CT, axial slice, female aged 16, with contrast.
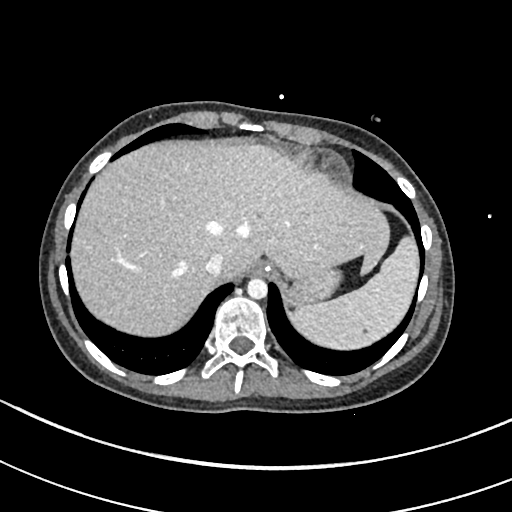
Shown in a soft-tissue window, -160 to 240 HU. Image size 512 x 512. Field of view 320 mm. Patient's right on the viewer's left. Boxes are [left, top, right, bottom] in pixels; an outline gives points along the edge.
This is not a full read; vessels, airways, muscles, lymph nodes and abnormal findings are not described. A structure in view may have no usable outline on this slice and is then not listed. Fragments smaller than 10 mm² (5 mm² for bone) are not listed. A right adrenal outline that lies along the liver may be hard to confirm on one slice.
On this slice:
[{"structure": "right lung", "location": ["outline 226,284 231,285 232,289 217,304 211,328 199,352 184,367 167,373 142,373 111,359 82,328 74,312 70,294 72,285 83,307 98,322 116,332 136,338 164,338 186,326 208,295", "outline 166,125 185,125 191,127 195,131 171,133 144,143 129,151 121,152 124,147 141,136 143,136 147,132"]},
{"structure": "liver", "location": ["outline 167,142 208,145 260,143 278,150 376,207 389,227 387,247 363,275 364,254 294,278 263,253 235,273 213,282 175,330 162,335 143,336 118,329 94,315 78,291 70,257 74,228 86,193 105,168 130,152"]},
{"structure": "spinal canal", "location": ["[231, 336, 251, 354]"]},
{"structure": "esophagus", "location": ["[252, 260, 276, 277]"]},
{"structure": "left lung", "location": ["outline 271,284 279,293 283,312 291,327 310,344 326,350 351,352 368,348 391,334 406,317 408,319 400,335 373,362 352,373 341,375 320,373 299,365 286,352 272,331 267,313 268,290", "outline 354,152 362,154 384,170 409,199 419,223 418,239 408,220 392,203 372,197 354,186 354,169 356,166"]},
{"structure": "heart", "location": ["outline 280,141 335,151 342,158 349,169 351,181 347,184 342,183 315,167 279,149 275,145"]},
{"structure": "stomach", "location": ["[286, 268, 343, 306]"]},
{"structure": "spleen", "location": ["outline 405,236 411,237 417,255 416,282 406,312 391,330 361,347 333,349 314,343 293,326 289,319 293,309 325,302 363,286 380,270 382,262"]},
{"structure": "bones", "location": ["[59, 265, 67, 293]", "[64, 204, 75, 228]", "outline 87,340 106,356 117,369 123,372 124,375 116,373 102,365 88,351 85,345 85,342", "[90, 152, 110, 173]", "outline 179,370 184,370 184,373 177,381 164,385 155,382 156,377 170,374", "outline 237,297 254,302 261,310 265,326 263,345 265,352 277,364 275,377 267,368 253,361 242,366 228,362 208,377 202,376 202,368 218,352 216,349 211,353 206,342 208,341 213,348 216,347 215,328 219,309 227,301 with a hole 241,334 251,339 255,346 247,353 238,355 228,347 228,343 234,336", "[234, 371, 242, 392]", "[240, 124, 262, 131]", "outline 305,371 310,371 335,378 339,381 339,383 334,386 324,386 318,384 313,382 306,375", "outline 403,334 407,334 407,337 399,351 385,363 375,368 374,366 382,360 385,354", "[397, 178, 414, 197]", "[418, 276, 427, 300]", "[421, 225, 431, 249]"]},
{"structure": "skin surface", "location": ["outline 198,100 309,114 353,124 378,136 413,171 439,211 449,240 455,275 453,310 447,335 435,360 418,379 380,401 341,411 188,413 154,409 119,397 87,379 66,358 48,326 38,283 42,236 64,181 99,140 130,116 162,104"]}]